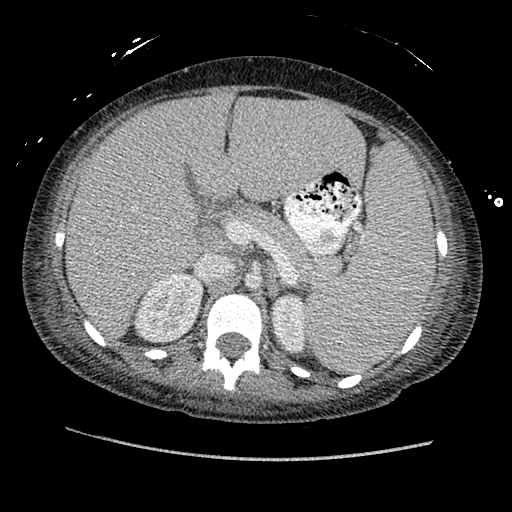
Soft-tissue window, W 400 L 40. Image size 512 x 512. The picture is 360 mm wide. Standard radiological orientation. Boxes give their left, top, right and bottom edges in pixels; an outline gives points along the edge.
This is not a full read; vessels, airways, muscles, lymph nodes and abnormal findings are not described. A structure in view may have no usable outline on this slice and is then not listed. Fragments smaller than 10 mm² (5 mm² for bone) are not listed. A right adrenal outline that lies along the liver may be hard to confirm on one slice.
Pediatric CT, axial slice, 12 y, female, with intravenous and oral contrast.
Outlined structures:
- Liver: outline (203, 94) (315, 100) (343, 114) (357, 127) (366, 143) (362, 188) (359, 190) (345, 173) (332, 169) (271, 201) (253, 202) (236, 194) (213, 199) (202, 193) (190, 164) (184, 159) (181, 163) (183, 184) (198, 208) (193, 231) (202, 250) (187, 268) (157, 278) (137, 302) (128, 333) (119, 339) (110, 339) (82, 311) (66, 277) (65, 230) (76, 185) (91, 155) (122, 124) (156, 104); area 184.3 cm²
- Right kidney: outline (175, 273) (188, 273) (200, 281) (202, 296) (199, 310) (192, 325) (182, 336) (165, 342) (149, 341) (140, 336) (134, 328) (138, 305) (155, 283); area 17.8 cm²
- Gallbladder: outline (185, 163) (191, 172) (197, 189) (201, 196) (198, 199) (196, 199) (193, 196) (186, 184) (184, 175); area 1.4 cm²
- Duodenum: outline (234, 197) (237, 199) (230, 211) (223, 215) (207, 219) (208, 212) (214, 204) (224, 202); area 1.8 cm²
- Vertebral canal: left=217, top=332, right=246, bottom=357
- Pancreas: outline (242, 202) (251, 203) (285, 223) (310, 255) (317, 257) (337, 255) (340, 261) (339, 272) (325, 279) (306, 279) (270, 234) (236, 216) (235, 208); area 12.3 cm²
- Left kidney: left=270, top=293, right=306, bottom=354; area 8.7 cm²
- Stomach: outline (331, 171) (342, 173) (349, 179) (359, 194) (362, 205) (343, 245) (332, 254) (316, 255) (305, 247) (288, 223) (283, 212) (283, 203) (284, 198) (291, 192); area 22.9 cm²
- Spleen: outline (378, 133) (395, 138) (410, 154) (421, 174) (433, 224) (433, 278) (421, 312) (399, 346) (367, 369) (340, 373) (324, 366) (310, 348) (306, 303) (314, 282) (330, 280) (344, 272) (360, 239) (366, 222) (364, 192) (368, 159); area 90.7 cm²
- Bone: left=56, top=233, right=63, bottom=246; outline (86, 322) (88, 322) (103, 338) (103, 345) (95, 341) (87, 332) (84, 324); left=145, top=349, right=166, bottom=358; outline (232, 294) (247, 297) (259, 310) (261, 323) (257, 349) (259, 371) (256, 373) (253, 370) (244, 370) (236, 378) (233, 388) (227, 389) (224, 387) (224, 376) (219, 370) (214, 368) (204, 370) (202, 368) (210, 310) (217, 300) with a hole (221, 334) (240, 335) (249, 344) (248, 349) (230, 364) (226, 364) (220, 359) (220, 353) (215, 347) (215, 340); left=291, top=367, right=309, bottom=377; left=338, top=374, right=361, bottom=387; outline (418, 326) (421, 329) (418, 340) (410, 349) (405, 352) (402, 352) (406, 340); left=436, top=232, right=447, bottom=255
- Body surface (skin): outline (234, 56) (279, 56) (310, 62) (345, 74) (384, 94) (423, 129) (448, 160) (467, 195) (479, 233) (482, 264) (481, 293) (471, 331) (446, 366) (410, 386) (382, 407) (336, 419) (281, 424) (229, 423) (161, 411) (110, 393) (75, 374) (49, 351) (32, 323) (22, 287) (24, 241) (38, 188) (62, 144) (90, 116) (127, 92) (176, 70)